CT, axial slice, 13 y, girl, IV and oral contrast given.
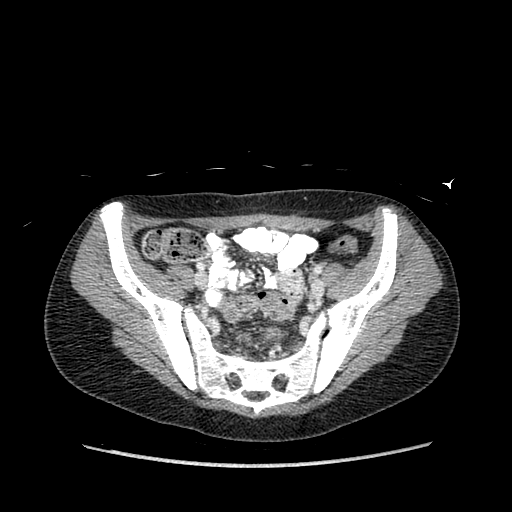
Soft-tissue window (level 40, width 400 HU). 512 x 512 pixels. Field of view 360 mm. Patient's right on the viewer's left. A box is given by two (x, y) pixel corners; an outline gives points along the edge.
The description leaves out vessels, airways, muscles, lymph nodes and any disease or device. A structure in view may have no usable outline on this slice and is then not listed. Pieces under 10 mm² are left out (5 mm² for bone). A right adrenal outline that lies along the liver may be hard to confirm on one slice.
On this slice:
Large bowel: (141, 226)-(208, 263); outline (293, 269) (301, 270) (305, 291) (297, 309) (288, 319) (276, 321) (261, 310) (249, 311) (234, 323) (230, 323) (224, 318) (220, 308) (220, 300) (224, 295) (245, 290) (277, 291) (279, 289) (279, 276) (283, 272); (237, 332)-(251, 345); (262, 326)-(283, 343); (329, 235)-(357, 253)
Small bowel: outline (252, 227) (264, 227) (287, 235) (304, 234) (312, 238) (317, 243) (317, 247) (308, 253) (297, 267) (279, 269) (278, 257) (274, 253) (250, 251) (237, 243) (228, 242) (227, 252) (242, 268) (252, 272) (254, 279) (240, 289) (222, 290) (219, 301) (215, 305) (209, 303) (206, 293) (212, 262) (207, 234) (230, 237); (262, 266)-(276, 288)
Bone: outline (113, 202) (122, 205) (123, 252) (132, 271) (152, 293) (177, 302) (182, 307) (180, 321) (192, 357) (196, 385) (194, 389) (190, 389) (173, 368) (148, 311) (116, 279) (100, 216) (102, 208); outline (385, 208) (395, 214) (398, 226) (394, 277) (386, 293) (368, 310) (348, 352) (327, 385) (314, 392) (315, 371) (305, 394) (295, 401) (264, 407) (257, 413) (251, 406) (210, 396) (198, 383) (196, 353) (184, 310) (191, 309) (218, 353) (257, 363) (283, 360) (296, 354) (305, 345) (311, 326) (323, 313) (326, 319) (318, 336) (317, 370) (323, 341) (332, 328) (327, 311) (341, 300) (359, 293) (377, 267) (383, 241) (382, 210) with a hole (230, 371) (242, 380) (242, 386) (232, 392) (223, 377) with a hole (278, 373) (285, 373) (290, 379) (284, 393) (277, 392) (270, 385) with a hole (244, 389) (267, 390) (270, 395) (260, 402) (251, 402) (241, 394)
Body surface (skin): outline (301, 189) (351, 190) (396, 200) (419, 218) (445, 250) (457, 283) (459, 329) (446, 365) (425, 388) (387, 409) (318, 437) (282, 443) (244, 443) (144, 419) (84, 393) (59, 372) (48, 351) (44, 334) (48, 290) (69, 240) (99, 204) (127, 194) (253, 194)